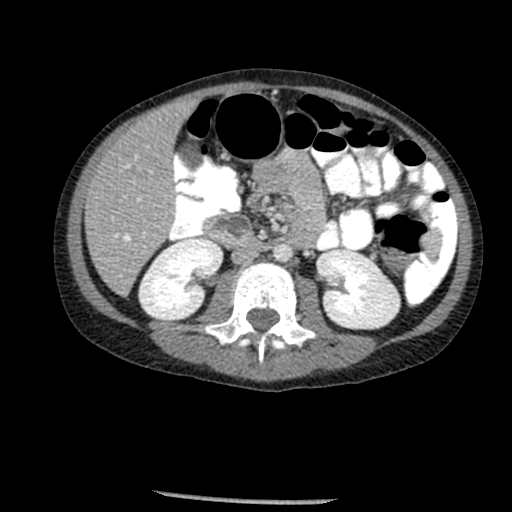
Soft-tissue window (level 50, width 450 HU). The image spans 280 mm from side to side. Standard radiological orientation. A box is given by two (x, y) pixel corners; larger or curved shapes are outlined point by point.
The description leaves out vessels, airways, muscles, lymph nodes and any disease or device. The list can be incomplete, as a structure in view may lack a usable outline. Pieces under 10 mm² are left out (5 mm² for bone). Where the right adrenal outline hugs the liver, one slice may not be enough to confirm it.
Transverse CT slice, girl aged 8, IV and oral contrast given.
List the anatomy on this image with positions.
- Liver: outline (195, 97) (199, 99) (180, 124) (172, 145) (175, 201) (171, 227) (142, 264) (127, 294) (120, 295) (102, 278) (88, 247) (85, 210) (91, 178) (116, 140) (129, 128) (166, 106)
- Gallbladder: (178, 143)-(203, 169)
- Spleen: (420, 228)-(442, 258)
- Stomach: outline (244, 92) (267, 97) (275, 105) (280, 116) (279, 141) (270, 153) (260, 158) (242, 159) (234, 156) (220, 142) (214, 128) (214, 120) (222, 100) (232, 94)
- Duodenum: (204, 213)-(251, 247)
- Small intestine: outline (300, 94) (332, 98) (393, 122) (421, 144) (443, 178) (456, 213) (457, 245) (445, 275) (418, 305) (409, 307) (406, 304) (403, 277) (419, 256) (423, 255) (430, 261) (439, 256) (444, 244) (439, 226) (430, 225) (410, 211) (393, 211) (377, 218) (373, 236) (362, 249) (333, 246) (305, 251) (298, 248) (266, 212) (252, 204) (254, 165) (271, 157) (281, 147) (284, 112)
- Large intestine: outline (204, 98) (218, 100) (211, 118) (211, 132) (235, 163) (240, 179) (237, 193) (241, 198) (241, 211) (214, 213) (201, 222) (202, 234) (172, 242) (169, 236) (174, 224) (177, 193) (173, 157) (194, 173) (204, 164) (202, 148) (186, 134) (188, 121); (374, 212)-(426, 275)
- Right kidney: outline (194, 237) (213, 241) (223, 252) (221, 263) (205, 290) (203, 300) (194, 312) (181, 319) (163, 320) (149, 315) (138, 301) (139, 287) (148, 268) (166, 248)
- Left kidney: outline (335, 248) (364, 255) (396, 287) (400, 297) (399, 308) (386, 324) (373, 329) (357, 328) (340, 325) (328, 317) (324, 307) (325, 288) (318, 275) (316, 260) (323, 252)
- Bones: outline (257, 264) (273, 264) (288, 273) (295, 295) (295, 320) (301, 327) (313, 332) (313, 337) (306, 338) (300, 345) (287, 343) (280, 335) (270, 332) (280, 319) (278, 312) (272, 307) (257, 306) (252, 307) (245, 316) (252, 331) (240, 334) (231, 343) (221, 343) (215, 335) (206, 331) (207, 326) (219, 324) (222, 320) (231, 317) (234, 308) (233, 296) (241, 272); (259, 341)-(264, 359); (272, 340)-(283, 348)
- Skin surface: outline (248, 68) (306, 71) (359, 86) (418, 122) (443, 145) (458, 165) (475, 200) (481, 223) (481, 276) (475, 300) (461, 328) (431, 359) (360, 383) (256, 391) (135, 365) (90, 342) (69, 319) (54, 270) (54, 224) (64, 184) (82, 151) (104, 126) (133, 105) (198, 78)